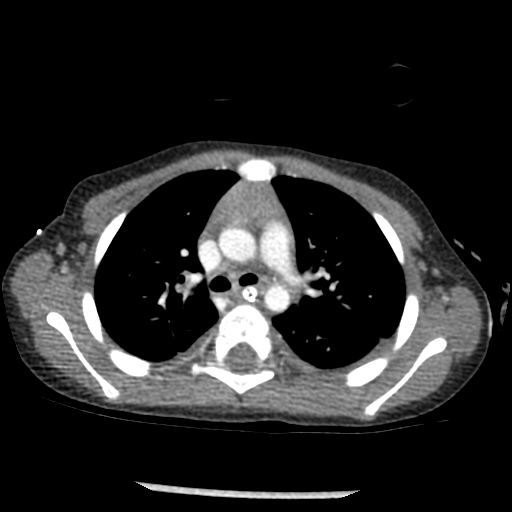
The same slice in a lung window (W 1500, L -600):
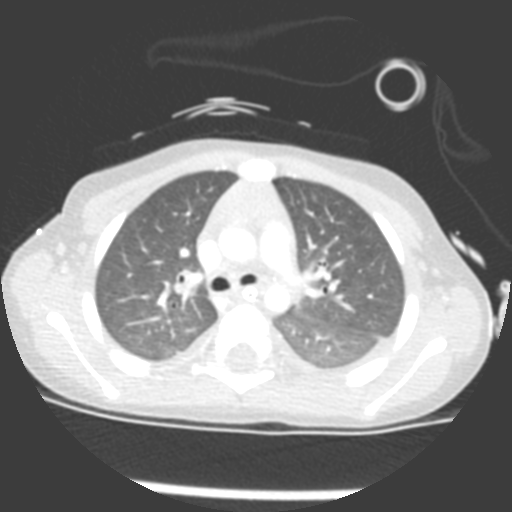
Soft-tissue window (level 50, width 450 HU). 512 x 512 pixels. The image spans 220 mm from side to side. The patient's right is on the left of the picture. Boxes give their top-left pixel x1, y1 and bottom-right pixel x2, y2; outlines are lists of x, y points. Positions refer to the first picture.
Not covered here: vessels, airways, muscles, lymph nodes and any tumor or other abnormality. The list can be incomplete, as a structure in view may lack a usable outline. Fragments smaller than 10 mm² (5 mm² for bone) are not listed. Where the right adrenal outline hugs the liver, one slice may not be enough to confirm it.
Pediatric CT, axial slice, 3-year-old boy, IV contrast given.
On this slice:
| Label | Position |
|---|---|
| Spinal canal | x1=226 y1=344 x2=256 y2=373 |
| Right lung | outline [205, 170, 227, 170, 237, 178, 215, 202, 197, 236, 195, 255, 199, 267, 194, 271, 184, 268, 176, 275, 173, 284, 164, 281, 164, 288, 155, 304, 165, 312, 168, 297, 173, 291, 181, 297, 183, 308, 201, 285, 217, 318, 185, 348, 177, 349, 162, 359, 147, 359, 123, 347, 108, 332, 96, 304, 96, 276, 112, 241, 134, 209, 165, 184, 186, 174] |
| Left lung | outline [279, 176, 324, 184, 352, 199, 377, 225, 401, 270, 403, 306, 393, 331, 379, 336, 366, 352, 342, 365, 323, 367, 303, 358, 274, 324, 275, 319, 291, 307, 299, 308, 304, 298, 314, 301, 324, 296, 322, 288, 316, 285, 318, 281, 328, 283, 326, 290, 330, 295, 339, 283, 321, 263, 313, 261, 303, 270, 298, 266, 294, 228, 273, 184] |
| Thymus | outline [244, 181, 267, 184, 275, 194, 289, 221, 290, 227, 280, 219, 269, 218, 230, 221, 206, 232, 207, 224, 224, 196, 236, 184] |
| Esophagus | x1=234 y1=286 x2=261 y2=302 |
| Skeleton | outline [50, 312, 58, 313, 65, 320, 72, 334, 72, 338, 85, 360, 103, 379, 117, 390, 118, 394, 115, 397, 109, 397, 104, 393, 100, 383, 83, 364, 64, 335, 59, 330, 48, 323, 46, 317]; outline [86, 293, 90, 294, 95, 306, 100, 323, 102, 337, 101, 341, 96, 339, 92, 334, 83, 314, 82, 300, 84, 294]; outline [122, 213, 124, 214, 124, 217, 119, 227, 100, 259, 96, 263, 95, 252, 102, 233, 107, 226]; x1=110 y1=350 x2=148 y2=376; outline [209, 362, 218, 368, 223, 368, 231, 373, 238, 375, 256, 374, 262, 371, 271, 371, 273, 373, 273, 376, 239, 393, 226, 383, 204, 371, 200, 371, 197, 373, 193, 372, 192, 370, 195, 364, 199, 367, 204, 368, 209, 365]; x1=215 y1=305 x2=270 y2=365; x1=239 y1=159 x2=274 y2=180; outline [378, 358, 384, 358, 387, 362, 384, 368, 374, 378, 359, 386, 348, 385, 347, 375, 349, 373, 356, 368]; outline [438, 337, 441, 337, 445, 340, 445, 347, 440, 352, 426, 358, 405, 382, 388, 397, 372, 414, 367, 414, 365, 412, 367, 406, 382, 396, 399, 382, 413, 366, 423, 349, 432, 340]; outline [375, 213, 381, 215, 394, 230, 401, 245, 403, 261, 401, 262, 396, 255, 378, 224, 374, 216]; outline [410, 295, 415, 296, 418, 304, 418, 314, 416, 322, 408, 338, 397, 349, 394, 349, 406, 301] |
| Outer skin contour | outline [206, 140, 286, 146, 352, 160, 385, 170, 410, 187, 472, 272, 492, 309, 493, 327, 489, 344, 470, 379, 447, 401, 428, 413, 369, 427, 235, 424, 137, 415, 69, 399, 43, 383, 27, 366, 16, 344, 1, 303, 1, 273, 18, 250, 59, 212, 74, 188, 86, 178, 166, 148] |